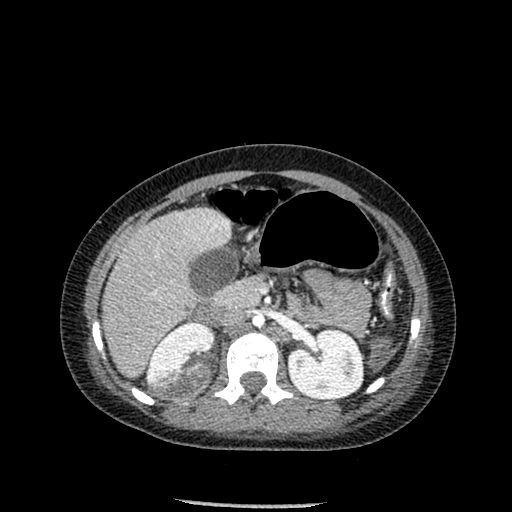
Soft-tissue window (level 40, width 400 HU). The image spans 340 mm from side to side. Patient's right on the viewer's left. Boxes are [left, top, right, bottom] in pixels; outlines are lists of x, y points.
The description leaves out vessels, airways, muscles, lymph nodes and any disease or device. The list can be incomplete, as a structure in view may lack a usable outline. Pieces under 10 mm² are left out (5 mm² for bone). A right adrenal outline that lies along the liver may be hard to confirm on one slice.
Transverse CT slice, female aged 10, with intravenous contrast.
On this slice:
| Label | Position |
|---|---|
| Liver | outline 190,208 209,208 220,213 229,223 229,239 222,245 199,250 188,260 184,268 184,282 195,300 189,316 177,322 156,342 143,372 138,377 129,377 117,367 108,345 103,320 106,284 121,251 140,228 161,216; 51.4 cm² |
| Right kidney | outline 187,322 202,324 213,333 213,343 199,355 200,360 210,364 211,378 207,386 190,399 165,400 149,390 148,366 152,354 162,339 174,328; 17.9 cm² |
| Gallbladder | [186, 247, 238, 300]; 9.3 cm² |
| Duodenum | [193, 302, 219, 324]; 2.2 cm² |
| Large intestine | [211, 186, 291, 226]; [376, 262, 396, 323]; 13.1 cm² |
| Pancreas | [214, 274, 269, 308]; 5.6 cm² |
| Spinal canal | [240, 371, 266, 390] |
| Stomach | outline 311,189 334,191 355,203 370,218 381,243 381,253 371,266 345,272 316,263 280,271 251,265 250,253 270,213 291,196; 36.5 cm² |
| Small intestine | outline 309,268 320,268 342,278 358,279 370,291 371,311 361,342 346,329 332,325 307,325 290,312 287,306 289,292 315,298 317,296 302,278 302,273; 17.5 cm² |
| Left kidney | outline 324,330 339,330 350,336 362,357 363,379 360,386 352,393 336,399 320,399 304,394 293,383 288,370 289,355 297,349 306,351 317,361 322,359 316,337; 17.1 cm² |
| Bones | [92, 322, 102, 349]; [132, 388, 153, 404]; outline 249,333 261,334 275,345 278,355 275,382 282,390 289,392 291,397 285,397 272,403 261,391 267,383 267,379 258,370 249,370 240,376 239,382 244,390 233,403 229,403 216,395 217,392 226,387 229,381 226,362 230,346 237,339; [367, 378, 383, 391]; [411, 319, 419, 337] |
| Skin surface | outline 244,144 310,146 360,164 387,182 408,202 443,257 455,299 455,341 447,370 426,406 403,427 378,441 334,451 235,451 170,443 125,425 101,411 81,392 68,369 60,339 62,288 72,257 95,221 120,196 150,176 194,156 |